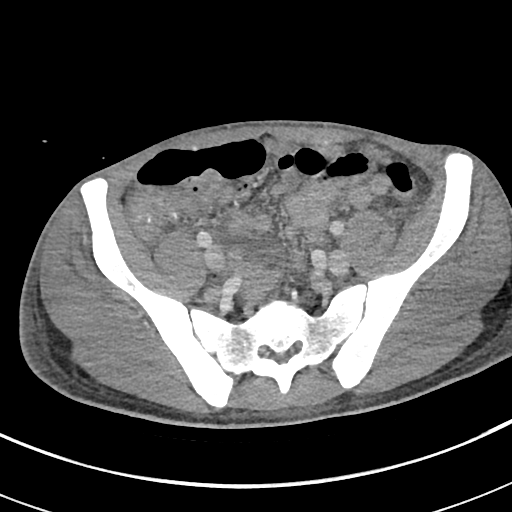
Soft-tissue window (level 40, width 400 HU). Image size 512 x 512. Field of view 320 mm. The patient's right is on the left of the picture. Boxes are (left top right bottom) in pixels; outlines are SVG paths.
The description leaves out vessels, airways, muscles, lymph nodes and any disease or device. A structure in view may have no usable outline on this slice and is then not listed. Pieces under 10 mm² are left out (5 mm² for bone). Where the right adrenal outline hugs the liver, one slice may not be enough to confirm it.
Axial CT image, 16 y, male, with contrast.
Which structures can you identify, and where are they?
Small intestine: outline M265 136L287 144L342 145L365 154L375 162L377 171L386 178L389 187L384 194L376 195L365 210L352 207L345 213L332 215L328 220L330 248L312 247L306 256L307 269L286 274L263 299L247 301L239 294L243 282L228 273L226 254L207 230L193 223L213 212L214 200L221 189L249 180L265 170L270 155Z; 64.1 cm²
Large intestine: outline M248 137L259 139L267 148V162L261 171L220 187L210 212L176 220L150 241H143L135 234L129 204L136 171L143 162L168 147H202Z; outline M359 142H370L376 144L385 149L394 158L407 162L410 165L416 189L408 203H401L396 198L392 191L390 182L383 171L382 164L372 156L359 150L357 148V144Z; 38.1 cm²
Bones: outline M456 153L469 157L472 164L468 211L463 227L454 242L412 284L383 335L369 369L358 383L348 388L340 383L332 366L346 337L320 362L298 369L284 393L271 376L258 375L251 370L235 373L224 369L232 379L227 402L221 407L208 403L194 388L148 313L135 298L101 271L93 255L91 224L81 187L86 182L101 178L107 184L106 210L115 242L128 269L144 287L180 302L189 315L193 309L201 310L236 327L274 301L285 302L317 319L343 290L358 284L367 287L369 281L407 269L421 256L440 218L446 187V160Z with a hole M297 339L303 343L302 350L287 363L277 364L257 355L262 344L282 351Z
Skin surface: outline M252 120L336 122L414 142L452 145L476 156L510 197V360L390 407L306 423L248 429L182 427L147 421L80 403L44 382L31 369L21 349L19 306L38 238L62 200L94 172L175 136L208 126Z